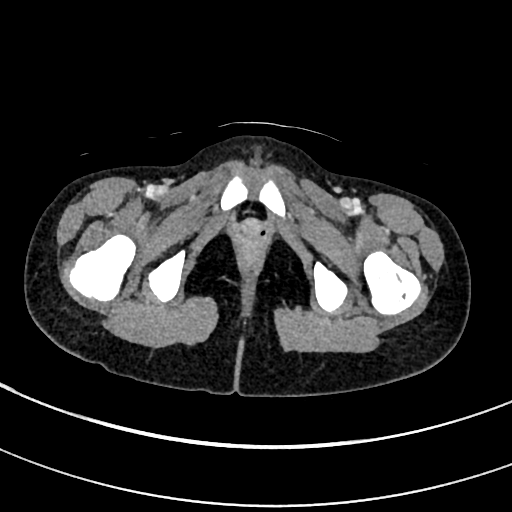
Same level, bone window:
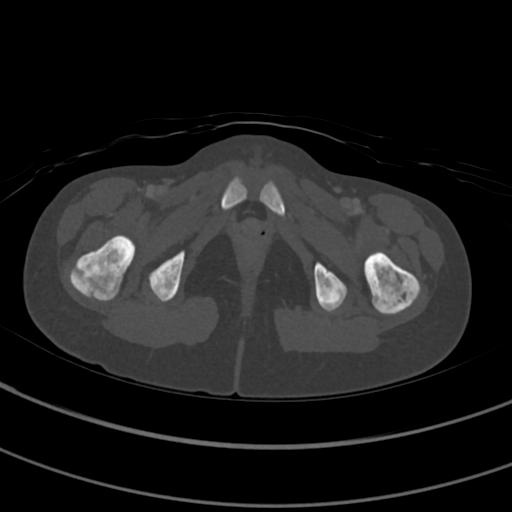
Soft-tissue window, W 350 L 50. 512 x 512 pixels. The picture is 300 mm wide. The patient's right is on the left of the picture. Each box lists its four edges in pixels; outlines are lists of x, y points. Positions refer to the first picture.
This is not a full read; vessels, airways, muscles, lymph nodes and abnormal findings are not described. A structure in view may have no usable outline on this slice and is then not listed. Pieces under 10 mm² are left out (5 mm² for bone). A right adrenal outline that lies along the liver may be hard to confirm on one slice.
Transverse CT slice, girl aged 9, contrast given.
Structures:
| Structure | Location |
|---|---|
| Right proximal femur | outline (116, 235) (126, 236) (135, 246) (132, 259) (122, 276) (117, 293) (108, 300) (85, 295) (70, 281) (72, 267) (80, 256) (98, 249); 9.6 cm² |
| Left proximal femur | left=363, top=251, right=419, bottom=314; 8.3 cm² |
| Other bones | left=149, top=250, right=184, bottom=301; left=221, top=177, right=247, bottom=210; outline (270, 181) (277, 188) (284, 204) (285, 212) (282, 216) (272, 211) (259, 198) (262, 188) (265, 184); left=314, top=262, right=346, bottom=311 |
| Skin surface | outline (245, 133) (272, 136) (288, 142) (333, 172) (382, 182) (415, 194) (432, 203) (448, 218) (467, 257) (471, 297) (463, 332) (440, 362) (408, 379) (349, 393) (315, 397) (213, 395) (159, 387) (115, 375) (70, 355) (42, 332) (26, 305) (26, 254) (38, 220) (67, 185) (82, 176) (109, 168) (177, 164) (215, 142) |